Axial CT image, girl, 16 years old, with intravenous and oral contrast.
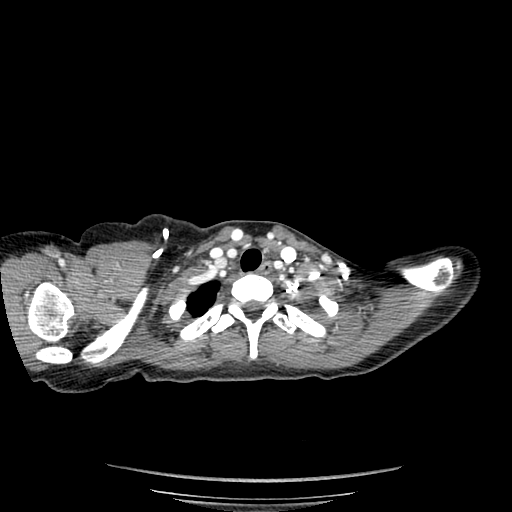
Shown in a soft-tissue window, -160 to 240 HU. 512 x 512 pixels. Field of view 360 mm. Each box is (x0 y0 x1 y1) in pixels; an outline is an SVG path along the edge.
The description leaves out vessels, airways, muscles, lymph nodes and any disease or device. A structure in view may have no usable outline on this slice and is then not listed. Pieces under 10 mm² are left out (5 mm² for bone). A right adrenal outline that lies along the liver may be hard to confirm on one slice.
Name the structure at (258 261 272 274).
Esophagus.
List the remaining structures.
- Right lung: (188 282 217 315)
- Spinal canal: (243 300 262 316)
- Bones: (28 282 73 341); (36 347 71 363); outline M141 292L145 293L142 304L138 309L129 330L124 336L118 348L105 359L100 361L92 362L83 357L82 356L86 354L84 349L87 346L94 342L98 337L103 335L117 321L122 319L130 312L138 294Z; (169 299 185 320); outline M215 305H221L220 314H228L231 316L234 321L233 323L222 331H218L215 333L212 331L211 328H208L200 336L192 340H184L181 336V331L187 325L202 316Z; outline M248 274L258 275L270 281L272 293L268 300L277 305V313L287 316L286 306L291 305L320 324L324 329L323 335L316 337L306 333L299 327H296L290 334L276 324L272 316L262 323L258 334L257 355L251 358L246 325L228 310V307L235 300L231 292L233 283Z with a hole M251 299L271 302L266 305L267 307L262 316L255 323L247 319L239 307L240 302Z; outline M320 294H323L338 305V310L334 316L330 317L319 302Z; (405 258 452 292)
- Skin surface: outline M153 214L201 226L231 220L277 222L368 268H378L401 256L441 246H459L476 258L479 280L466 304L441 328L380 367L358 375L189 382L130 377L81 393L57 391L35 379L20 355L1 296V238L24 231H45L75 238L97 224L134 222Z